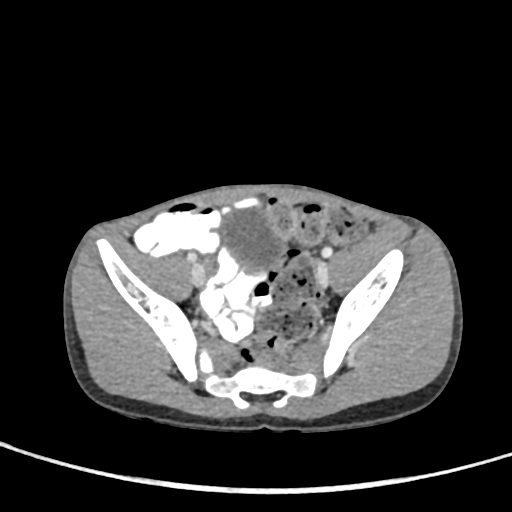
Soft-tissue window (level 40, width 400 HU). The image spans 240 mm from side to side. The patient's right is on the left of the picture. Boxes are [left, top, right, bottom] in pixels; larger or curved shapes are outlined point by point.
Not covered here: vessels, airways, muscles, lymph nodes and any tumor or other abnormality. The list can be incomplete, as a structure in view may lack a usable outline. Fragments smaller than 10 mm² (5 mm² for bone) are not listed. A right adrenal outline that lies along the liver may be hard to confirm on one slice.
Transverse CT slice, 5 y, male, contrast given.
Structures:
[{"structure": "small bowel", "location": ["outline 259,194 266,195 263,207 250,205 228,210 218,223 221,242 236,262 252,274 265,272 270,298 270,302 256,312 255,329 233,343 218,333 198,301 207,275 201,255 195,249 179,249 163,257 152,257 136,245 134,232 171,204 192,202 201,206 217,206"]},
{"structure": "bladder", "location": ["outline 248,207 261,208 284,242 278,259 270,267 257,273 244,267 231,254 220,235 220,223 224,215"]},
{"structure": "large bowel", "location": ["outline 272,195 302,202 350,206 364,214 371,226 365,237 351,244 335,247 323,239 310,250 315,259 315,277 327,296 327,302 313,335 293,348 280,370 246,365 237,355 238,343 256,331 258,311 272,303 267,272 279,261 285,246 284,237 266,212 265,201"]},
{"structure": "bone", "location": ["outline 100,239 108,242 137,278 151,290 173,302 185,316 196,341 194,363 197,376 193,381 189,381 184,376 151,326 117,290 101,258 97,244", "[200, 351, 212, 372]", "outline 252,367 266,369 287,376 312,374 316,380 313,392 307,396 290,395 284,405 276,407 274,402 286,396 288,394 286,390 277,389 267,393 241,390 238,396 248,405 244,408 239,408 231,398 215,395 206,388 206,380 212,375 220,379 231,378 241,370", "outline 394,249 401,252 403,263 393,291 367,327 348,346 337,368 325,376 324,357 344,298 386,254"]},
{"structure": "body surface (skin)", "location": ["outline 235,184 292,184 321,190 414,218 441,239 452,258 459,283 462,334 453,371 431,403 406,417 354,429 311,433 228,432 134,419 100,406 85,393 70,365 63,320 66,273 82,238 90,229 107,220 209,188"]}]